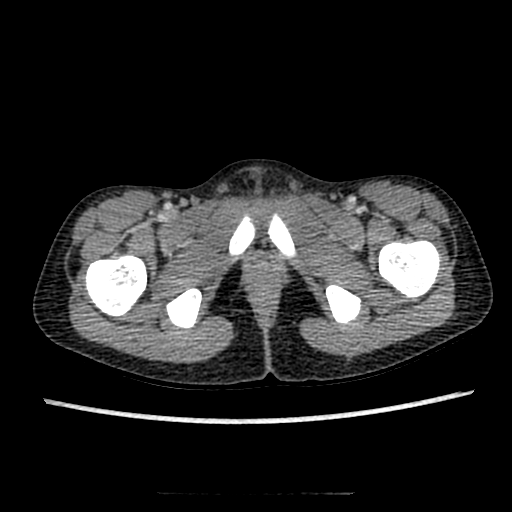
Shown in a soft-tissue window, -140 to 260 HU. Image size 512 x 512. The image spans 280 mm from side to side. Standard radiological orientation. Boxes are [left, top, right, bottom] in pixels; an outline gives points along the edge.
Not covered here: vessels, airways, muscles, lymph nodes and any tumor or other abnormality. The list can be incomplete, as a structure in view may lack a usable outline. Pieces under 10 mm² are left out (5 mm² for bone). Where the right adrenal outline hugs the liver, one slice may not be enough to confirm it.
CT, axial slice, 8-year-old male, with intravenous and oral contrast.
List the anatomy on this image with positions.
- Right proximal femur: outline 127,257 136,258 143,264 146,284 126,312 120,315 110,314 102,310 93,299 87,282 88,270 95,262 115,262
- Left proximal femur: outline 419,241 429,242 435,249 438,258 438,270 424,293 417,296 408,296 380,272 380,254 382,249 389,244 405,245
- Other bones: [166, 288, 201, 328]; [229, 216, 254, 254]; outline 274,215 276,215 281,220 292,239 294,248 293,252 289,255 283,253 278,248 272,241 268,233; [326, 285, 360, 323]
- Outer skin contour: outline 247,159 276,160 327,180 399,174 434,183 455,201 475,236 491,281 492,296 487,314 469,331 378,372 331,381 262,379 231,385 186,385 138,376 64,349 41,331 33,312 38,278 54,237 78,202 109,186 193,186 225,166